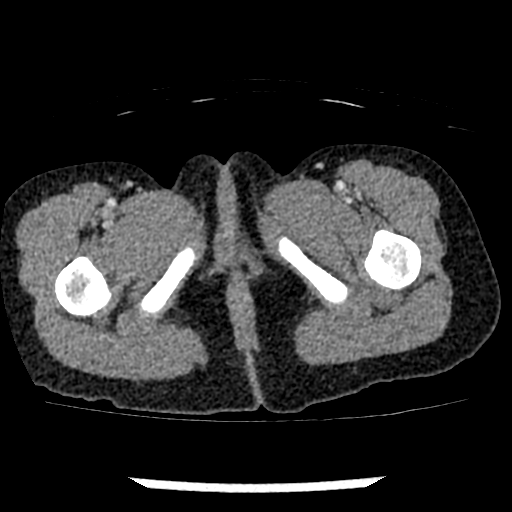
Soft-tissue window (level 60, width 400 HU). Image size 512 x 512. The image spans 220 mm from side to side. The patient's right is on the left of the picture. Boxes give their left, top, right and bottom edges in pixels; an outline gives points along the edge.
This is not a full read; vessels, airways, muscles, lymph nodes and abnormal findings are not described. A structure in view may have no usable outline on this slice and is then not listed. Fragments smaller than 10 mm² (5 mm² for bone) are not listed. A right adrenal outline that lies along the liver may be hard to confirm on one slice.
Axial CT, girl, 5 years old, contrast-enhanced.
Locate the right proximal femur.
Outline (82, 255) (87, 257) (102, 273) (109, 288) (110, 297) (107, 303) (96, 312) (86, 316) (76, 316) (68, 313) (60, 305) (55, 296) (54, 283) (57, 275) (63, 268) (76, 257); about 4.6 cm² on this slice.
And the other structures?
- Left proximal femur: outline (378, 230) (388, 230) (405, 236) (419, 250) (421, 257) (419, 273) (415, 280) (406, 287) (400, 289) (385, 287) (371, 278) (365, 269) (364, 261) (372, 245) (373, 236); about 4.8 cm² on this slice
- Other bones: outline (186, 248) (190, 248) (192, 250) (194, 258) (191, 265) (178, 282) (165, 303) (155, 312) (149, 312) (142, 309) (141, 303) (144, 297) (162, 278) (175, 257); outline (283, 237) (297, 246) (311, 262) (346, 287) (347, 293) (342, 301) (333, 302) (326, 299) (318, 289) (280, 253) (279, 241)
- Outer skin contour: outline (344, 144) (392, 145) (421, 153) (437, 163) (463, 195) (481, 234) (499, 289) (499, 314) (495, 327) (471, 356) (441, 373) (381, 383) (293, 413) (178, 415) (135, 411) (56, 394) (31, 375) (1, 304) (4, 300) (0, 271) (1, 209) (25, 182) (53, 169) (98, 161) (131, 164) (164, 179) (201, 156) (251, 153) (276, 166) (286, 167) (317, 150)